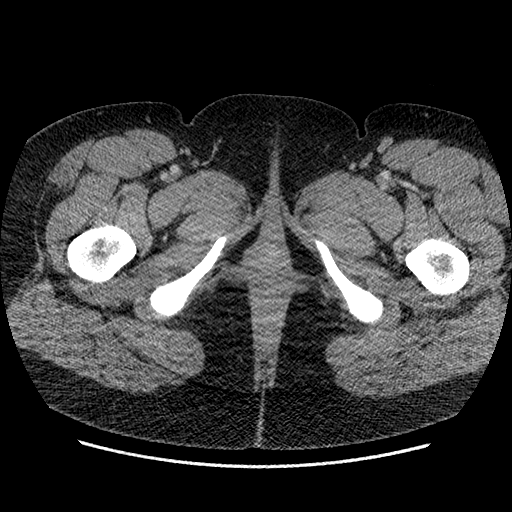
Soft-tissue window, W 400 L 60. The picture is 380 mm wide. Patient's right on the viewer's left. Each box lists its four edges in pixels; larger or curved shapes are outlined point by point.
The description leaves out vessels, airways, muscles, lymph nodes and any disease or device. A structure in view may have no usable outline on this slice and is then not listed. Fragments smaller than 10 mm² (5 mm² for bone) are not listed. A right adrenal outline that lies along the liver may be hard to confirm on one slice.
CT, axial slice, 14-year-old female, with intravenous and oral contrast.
Anatomy:
Right proximal femur: outline (104, 227) (117, 227) (124, 230) (135, 246) (135, 253) (109, 278) (93, 282) (77, 273) (70, 266) (67, 249) (69, 244) (80, 235). Left proximal femur: outline (430, 238) (455, 246) (467, 259) (467, 278) (464, 284) (453, 292) (445, 294) (431, 293) (406, 263) (405, 256). Other bones: outline (224, 236) (226, 240) (220, 254) (213, 265) (198, 280) (190, 291) (182, 307) (171, 315) (160, 315) (151, 305) (150, 298) (153, 292) (158, 287) (173, 282) (189, 273) (205, 257) (216, 240) (219, 237); outline (317, 240) (327, 247) (338, 269) (353, 284) (365, 291) (368, 291) (381, 302) (382, 312) (376, 320) (372, 322) (363, 321) (350, 311) (341, 290) (327, 271) (321, 253) (316, 245). The skin surface is at outline (237, 94) (310, 98) (334, 106) (357, 121) (388, 104) (421, 104) (465, 116) (479, 132) (499, 178) (510, 217) (510, 294) (489, 359) (472, 391) (450, 418) (400, 437) (322, 451) (216, 451) (162, 445) (100, 431) (61, 415) (41, 394) (14, 339) (1, 293) (1, 218) (26, 144) (44, 127) (90, 108) (126, 102) (162, 102) (185, 116) (191, 116) (218, 99).